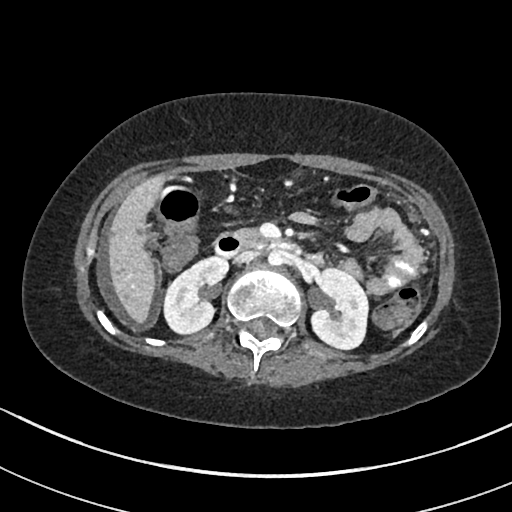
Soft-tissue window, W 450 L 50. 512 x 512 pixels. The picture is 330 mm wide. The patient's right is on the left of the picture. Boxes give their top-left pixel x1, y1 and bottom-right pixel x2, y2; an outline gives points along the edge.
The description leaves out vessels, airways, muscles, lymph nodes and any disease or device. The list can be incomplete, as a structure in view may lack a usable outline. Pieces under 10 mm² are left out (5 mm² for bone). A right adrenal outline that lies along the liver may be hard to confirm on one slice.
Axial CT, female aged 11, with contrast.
Anatomy:
Spinal canal: outline [259, 317, 265, 317, 274, 323, 275, 331, 271, 335, 264, 338, 258, 338, 251, 332, 251, 322]
Liver: outline [160, 175, 166, 177, 147, 213, 142, 244, 153, 266, 155, 285, 148, 314, 139, 323, 125, 310, 112, 282, 109, 263, 110, 228, 126, 196, 140, 183]
Pancreas: outline [243, 228, 257, 228, 259, 233, 263, 237, 267, 238, 269, 241, 267, 243, 255, 245, 246, 250, 241, 250, 240, 249, 242, 246, 242, 239, 238, 230]
Duodenum: outline [225, 231, 236, 232, 239, 235, 241, 242, 241, 245, 236, 254, 229, 259, 215, 253, 214, 249, 216, 238, 220, 233]; outline [273, 241, 294, 243, 297, 245, 292, 250, 279, 247, 275, 247, 269, 250, 257, 250, 255, 248, 260, 245, 266, 245]
Small intestine: outline [296, 211, 301, 211, 309, 214, 315, 217, 317, 220, 313, 225, 297, 223, 289, 220, 288, 217]; x1=307 y1=253 x2=324 y2=267; outline [351, 257, 355, 258, 362, 270, 361, 280, 359, 280, 353, 274, 342, 267, 344, 261]; outline [386, 207, 397, 212, 401, 223, 409, 229, 422, 248, 424, 260, 419, 266, 417, 279, 411, 279, 389, 293, 377, 295, 365, 289, 366, 280, 369, 277, 380, 278, 383, 275, 389, 257, 401, 253, 399, 249, 395, 248, 399, 243, 392, 240, 392, 231, 384, 233, 379, 227, 364, 242, 349, 240, 346, 233, 358, 213]
Large intestine: outline [176, 188, 190, 190, 199, 198, 199, 218, 196, 230, 198, 251, 181, 269, 169, 272, 162, 268, 161, 247, 165, 239, 165, 233, 157, 209, 163, 196]; outline [363, 183, 373, 186, 377, 190, 376, 197, 368, 205, 349, 211, 343, 206, 337, 208, 331, 204, 332, 195, 336, 189, 349, 189]; outline [403, 286, 414, 286, 418, 290, 421, 300, 419, 313, 411, 321, 395, 329, 383, 330, 379, 328, 372, 320, 372, 312, 374, 308, 388, 300, 398, 289]
Right kidney: outline [210, 256, 218, 256, 228, 263, 227, 273, 219, 281, 209, 286, 203, 286, 198, 291, 199, 299, 212, 305, 212, 319, 207, 326, 198, 331, 189, 334, 178, 333, 168, 326, 164, 317, 163, 306, 166, 292, 181, 273]
Left kidney: outline [327, 268, 336, 268, 349, 274, 361, 286, 367, 297, 368, 312, 365, 334, 361, 343, 352, 349, 339, 349, 327, 344, 317, 336, 311, 325, 312, 313, 320, 309, 326, 310, 335, 321, 340, 318, 340, 312, 334, 308, 333, 298, 323, 289, 321, 273]
Skeleton: x1=87 y1=248 x2=93 y2=256; x1=97 y1=311 x2=115 y2=333; x1=146 y1=338 x2=163 y2=345; outline [255, 270, 268, 270, 278, 273, 295, 287, 299, 294, 300, 314, 290, 325, 280, 325, 264, 315, 245, 321, 240, 320, 231, 312, 228, 306, 228, 297, 232, 287, 242, 276]; outline [243, 330, 251, 334, 260, 342, 269, 337, 276, 337, 280, 340, 280, 346, 276, 350, 269, 349, 261, 355, 256, 370, 254, 370, 253, 366, 253, 352, 248, 347, 244, 347, 240, 343, 240, 333]; x1=408 y1=322 x2=426 y2=343
Outer skin contour: outline [220, 92, 301, 94, 360, 102, 413, 122, 444, 148, 473, 196, 491, 245, 499, 285, 499, 334, 490, 358, 477, 374, 442, 395, 373, 419, 331, 427, 244, 429, 175, 419, 126, 405, 73, 380, 42, 354, 24, 320, 22, 278, 32, 236, 54, 193, 88, 152, 130, 117, 178, 98]